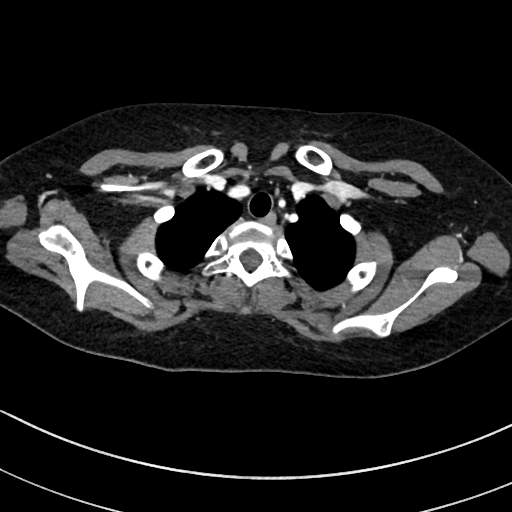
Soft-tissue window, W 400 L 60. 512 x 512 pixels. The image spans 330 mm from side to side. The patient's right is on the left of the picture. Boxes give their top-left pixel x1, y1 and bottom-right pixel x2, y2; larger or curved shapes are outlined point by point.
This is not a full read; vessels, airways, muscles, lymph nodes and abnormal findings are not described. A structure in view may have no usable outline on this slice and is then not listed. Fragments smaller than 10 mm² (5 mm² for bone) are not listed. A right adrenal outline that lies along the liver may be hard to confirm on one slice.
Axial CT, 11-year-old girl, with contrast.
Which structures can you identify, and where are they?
Right lung at outline [203, 191, 218, 192, 234, 200, 241, 207, 241, 212, 215, 237, 195, 264, 185, 269, 176, 269, 167, 265, 158, 253, 156, 245, 158, 230, 174, 217, 176, 209, 181, 204]; about 16.7 cm² on this slice. The spinal canal is at x1=241 y1=249 x2=260 y2=267. Esophagus: x1=258 y1=212 x2=276 y2=224. The left lung is at outline [313, 195, 320, 197, 337, 214, 340, 226, 351, 235, 355, 247, 352, 264, 344, 278, 322, 290, 314, 288, 301, 276, 294, 264, 294, 257, 285, 236, 287, 226, 299, 218, 298, 204]; about 18.7 cm² on this slice. Skeleton at outline [52, 226, 63, 226, 80, 244, 87, 262, 93, 268, 125, 282, 144, 297, 149, 306, 115, 285, 93, 280, 85, 290, 83, 306, 79, 309, 77, 306, 75, 282, 70, 273, 67, 260, 60, 253, 47, 249, 40, 242, 39, 235]; x1=137 y1=252 x2=162 y2=279; x1=154 y1=206 x2=174 y2=222; x1=183 y1=149 x2=222 y2=177; outline [280, 238, 286, 242, 291, 257, 285, 257, 277, 252, 275, 256, 282, 267, 287, 271, 287, 275, 265, 277, 248, 285, 233, 272, 229, 275, 226, 271, 218, 271, 208, 276, 202, 274, 202, 269, 204, 267, 223, 257, 228, 252, 228, 248, 234, 244, 246, 241, 266, 242, 269, 243, 275, 251, 277, 241] with a hole [249, 247, 255, 249, 263, 258, 262, 263, 251, 273, 248, 273, 243, 268, 238, 257, 243, 250]; outline [219, 236, 223, 236, 225, 238, 227, 244, 226, 248, 216, 255, 213, 254, 207, 256, 206, 253, 213, 242]; outline [245, 222, 255, 222, 262, 224, 271, 229, 271, 234, 267, 235, 254, 227, 251, 227, 231, 237, 230, 233, 234, 227]; x1=296 y1=145 x2=331 y2=175; outline [438, 267, 447, 267, 454, 270, 457, 274, 457, 277, 452, 282, 435, 282, 425, 288, 394, 318, 389, 333, 386, 335, 379, 335, 373, 330, 364, 326, 348, 326, 337, 332, 333, 330, 337, 324, 347, 319, 363, 315, 379, 315, 394, 310, 412, 298, 421, 288, 427, 277]; x1=340 y1=214 x2=360 y2=234; x1=348 y1=262 x2=375 y2=290. The outer skin contour is at outline [152, 102, 274, 106, 318, 112, 380, 112, 411, 118, 445, 132, 510, 180, 510, 322, 432, 365, 396, 375, 359, 379, 273, 371, 223, 373, 157, 369, 75, 349, 2, 309, 1, 158, 92, 114].